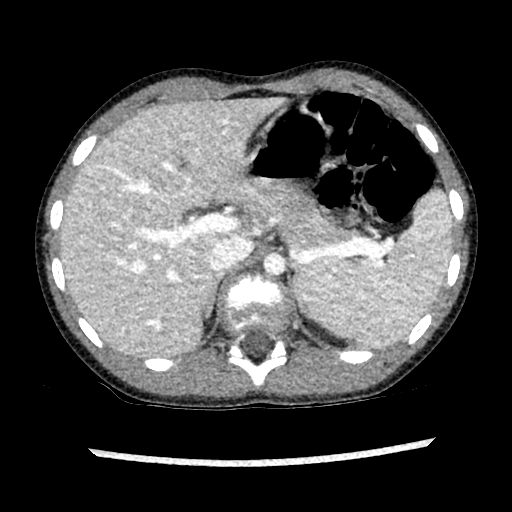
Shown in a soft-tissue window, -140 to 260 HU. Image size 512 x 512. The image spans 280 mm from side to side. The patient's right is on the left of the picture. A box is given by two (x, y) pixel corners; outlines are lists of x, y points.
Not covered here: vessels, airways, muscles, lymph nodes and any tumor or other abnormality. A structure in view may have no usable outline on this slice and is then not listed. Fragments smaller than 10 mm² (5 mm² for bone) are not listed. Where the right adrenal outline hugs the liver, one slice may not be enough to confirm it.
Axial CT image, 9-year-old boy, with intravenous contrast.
Structures:
| Organ or tissue | Where |
|---|---|
| Liver | outline (274, 96) (285, 99) (257, 124) (243, 150) (244, 174) (255, 188) (247, 205) (199, 205) (176, 225) (166, 228) (144, 225) (138, 232) (148, 240) (172, 248) (193, 238) (228, 230) (207, 254) (207, 264) (214, 273) (214, 280) (201, 317) (203, 335) (198, 348) (191, 353) (169, 356) (132, 355) (118, 349) (85, 318) (74, 300) (64, 272) (63, 214) (68, 193) (80, 168) (108, 133) (151, 106) (179, 101) |
| Right adrenal gland | outline (216, 283) (217, 289) (213, 308) (209, 316) (205, 318) (204, 314) (212, 299) |
| Spinal canal | (242, 328)-(272, 357) |
| Stomach | outline (295, 112) (314, 115) (327, 129) (327, 149) (319, 174) (311, 181) (296, 185) (255, 184) (245, 170) (254, 141) (274, 121) |
| Pancreas | outline (268, 189) (293, 189) (300, 192) (330, 222) (350, 231) (351, 236) (339, 243) (306, 249) (296, 249) (290, 246) (277, 229) (259, 225) (250, 213) (249, 205) (252, 198) |
| Spleen | outline (435, 188) (444, 192) (451, 215) (449, 261) (435, 299) (401, 339) (384, 347) (362, 347) (329, 331) (304, 313) (294, 288) (294, 274) (298, 268) (324, 256) (339, 256) (356, 264) (379, 266) (387, 259) (399, 236) (412, 225) (418, 202) |
| Large intestine | outline (323, 90) (357, 92) (374, 99) (411, 130) (433, 160) (437, 168) (434, 184) (399, 223) (384, 223) (365, 207) (362, 198) (364, 171) (361, 168) (327, 158) (330, 130) (318, 115) (302, 105) (310, 96) |
| Small intestine | (309, 163)-(362, 226) |
| Bones | (50, 201)-(63, 228); (52, 259)-(64, 288); outline (91, 136) (95, 138) (93, 147) (80, 163) (75, 164) (73, 162) (73, 157) (76, 149) (84, 140); (79, 319)-(101, 346); (146, 358)-(172, 371); (227, 277)-(281, 309); outline (278, 343) (281, 343) (283, 345) (285, 351) (285, 360) (282, 364) (272, 368) (266, 374) (263, 381) (260, 384) (256, 384) (251, 376) (243, 368) (236, 365) (230, 360) (230, 351) (235, 346) (240, 351) (244, 359) (257, 366) (271, 357) (272, 352); (252, 316)-(257, 320); (340, 350)-(371, 363); (409, 315)-(431, 342); (417, 125)-(437, 151); (447, 255)-(459, 284); (450, 191)-(463, 218) |
| Skin surface | outline (326, 60) (367, 66) (407, 90) (437, 123) (467, 175) (477, 211) (477, 250) (467, 295) (455, 321) (430, 353) (399, 382) (360, 401) (308, 407) (263, 404) (237, 409) (182, 409) (145, 403) (113, 389) (74, 352) (60, 333) (44, 299) (36, 267) (35, 234) (40, 202) (72, 138) (114, 94) (157, 72) (204, 68) (260, 75) |